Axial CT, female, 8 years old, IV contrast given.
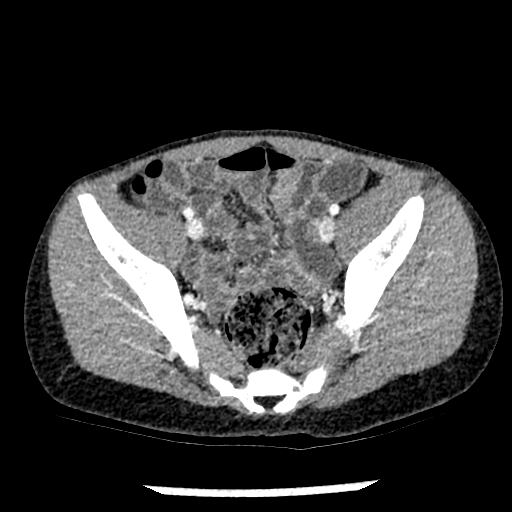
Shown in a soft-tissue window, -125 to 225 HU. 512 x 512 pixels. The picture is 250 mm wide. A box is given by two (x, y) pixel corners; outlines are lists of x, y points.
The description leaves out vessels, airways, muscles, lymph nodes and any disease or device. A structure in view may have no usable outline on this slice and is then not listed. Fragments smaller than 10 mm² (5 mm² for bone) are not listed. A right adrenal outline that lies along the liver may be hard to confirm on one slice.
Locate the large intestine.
At (130, 173)-(153, 205).
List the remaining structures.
Small intestine: outline (254, 145) (323, 164) (360, 162) (367, 167) (368, 175) (357, 193) (333, 202) (317, 223) (320, 241) (333, 249) (339, 264) (335, 277) (320, 295) (309, 298) (282, 283) (255, 285) (237, 293) (219, 324) (213, 327) (206, 317) (208, 302) (186, 280) (180, 266) (191, 242) (198, 242) (212, 254) (231, 251) (233, 243) (219, 230) (206, 231) (202, 218) (189, 204) (176, 216) (153, 215) (148, 207) (154, 179) (146, 175) (143, 168) (153, 159) (198, 162) with a hole (271, 176) (277, 178) (268, 195) (284, 223) (284, 241) (269, 260) (252, 266) (250, 257) (266, 248) (274, 234) (274, 226) (262, 206) (263, 188) with a hole (192, 186) (211, 187) (214, 191) (189, 198) (185, 193) with a hole (231, 187) (240, 191) (247, 204) (261, 210) (264, 218) (260, 223) (248, 222) (242, 229) (237, 228) (238, 221) (225, 211) (222, 204) (223, 194)
Rectum: outline (266, 286) (284, 286) (299, 295) (311, 312) (314, 331) (306, 350) (294, 363) (260, 371) (244, 366) (236, 358) (224, 338) (222, 324) (234, 299) (248, 290)
Bones: outline (84, 193) (94, 198) (116, 231) (133, 248) (171, 272) (197, 351) (196, 367) (188, 365) (173, 349) (139, 296) (97, 248) (78, 200) (78, 196); outline (320, 367) (325, 371) (325, 377) (319, 391) (307, 394) (299, 399) (290, 410) (285, 412) (277, 412) (274, 409) (286, 396) (284, 393) (254, 395) (252, 397) (253, 401) (263, 408) (263, 411) (256, 412) (250, 411) (235, 396) (221, 395) (210, 382) (210, 375) (215, 374) (228, 381) (234, 388) (243, 389) (247, 386) (248, 376) (252, 372) (273, 369) (295, 380) (302, 386) (308, 374); outline (416, 196) (423, 200) (424, 208) (414, 242) (389, 279) (375, 307) (366, 315) (363, 324) (354, 329) (344, 308) (344, 288) (349, 263) (386, 228) (403, 205)
Skin surface: outline (227, 129) (286, 129) (325, 136) (426, 164) (459, 189) (487, 230) (499, 267) (503, 297) (501, 323) (493, 349) (481, 373) (466, 390) (438, 407) (354, 435) (237, 439) (192, 437) (135, 427) (76, 411) (47, 392) (28, 356) (23, 311) (34, 248) (60, 197) (74, 182) (92, 172) (175, 140)